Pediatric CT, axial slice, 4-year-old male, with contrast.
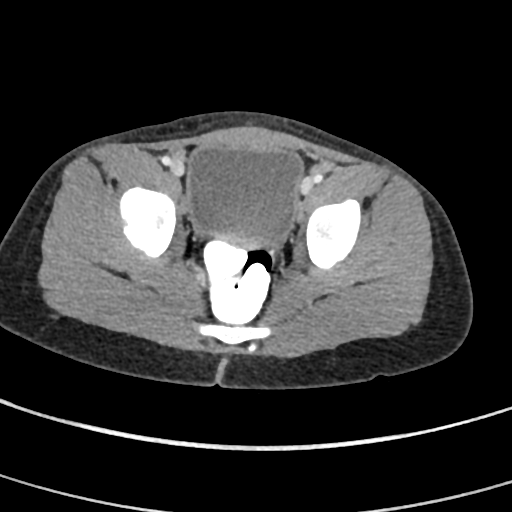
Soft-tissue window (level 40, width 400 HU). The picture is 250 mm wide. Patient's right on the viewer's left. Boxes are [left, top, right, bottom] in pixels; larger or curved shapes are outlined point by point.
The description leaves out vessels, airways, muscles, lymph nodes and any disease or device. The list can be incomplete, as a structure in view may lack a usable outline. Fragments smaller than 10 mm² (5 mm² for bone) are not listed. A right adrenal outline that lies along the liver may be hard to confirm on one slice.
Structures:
| Structure | Location |
|---|---|
| Urinary bladder | outline 205,145 280,148 296,155 299,162 296,208 283,238 275,242 235,241 194,225 187,196 187,171 192,153 |
| Large intestine | outline 215,238 244,249 245,260 236,272 224,277 210,279 208,277 202,253 205,245 210,240 |
| Rectum | outline 256,247 269,251 273,256 272,273 261,306 253,317 243,323 222,321 213,314 210,308 209,285 215,280 227,278 237,273 246,262 247,250 |
| Skeleton | outline 132,188 142,188 162,193 173,203 175,210 173,233 166,248 155,257 149,256 135,247 124,232 125,221 120,211 120,201 123,195; outline 203,326 266,328 268,330 268,333 263,337 246,339 236,343 228,343 213,335 204,334 201,331 201,328; outline 347,200 354,200 359,206 359,226 355,241 342,259 328,268 319,267 312,261 308,252 306,231 310,217 319,207 |
| Outer skin contour | outline 227,110 270,113 313,125 387,158 431,193 453,228 471,285 471,323 454,352 417,371 348,387 245,393 173,387 110,375 52,355 1,330 1,233 11,223 37,180 56,160 72,149 103,136 194,114 |